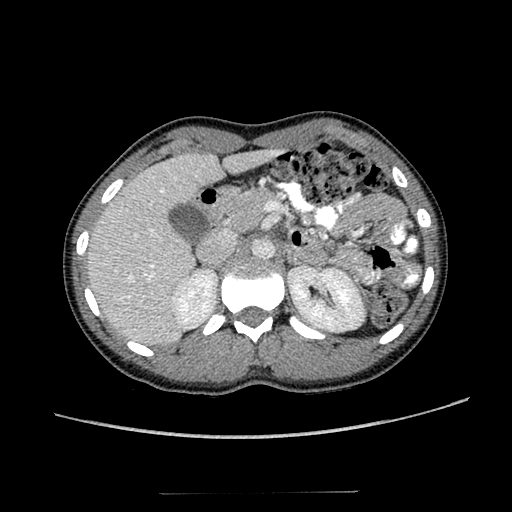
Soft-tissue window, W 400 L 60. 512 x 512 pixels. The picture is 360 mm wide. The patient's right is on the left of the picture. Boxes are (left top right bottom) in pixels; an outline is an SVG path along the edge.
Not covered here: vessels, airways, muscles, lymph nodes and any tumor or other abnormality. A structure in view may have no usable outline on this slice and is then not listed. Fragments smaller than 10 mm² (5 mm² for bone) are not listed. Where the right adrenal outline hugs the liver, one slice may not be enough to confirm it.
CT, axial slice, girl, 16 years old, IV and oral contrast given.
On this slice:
Liver at outline M277 148L284 150L249 167L227 171L219 178L202 183L186 198L165 210L167 224L186 243L192 257L190 267L171 292V310L179 335L170 343L158 345L140 343L123 335L100 305L88 272L90 237L112 200L143 171L176 156L207 152L214 154L220 163L234 154Z. Gallbladder at (168 201 216 243). Right kidney: (172 267 218 331). The duodenum is at (194 184 238 212). Stomach: (229 178 244 190). The pancreas is at outline M258 190H268L274 195L275 198L268 199L263 203L262 210L264 216L256 226L247 231H240L234 227L229 219L230 210L244 197Z. Vertebral canal: (242 306 263 327). Large bowel: outline M323 140L337 142L372 159L387 175L389 187L381 191L357 188L337 201L314 204L307 199L298 179H273L266 171V164L276 156Z; (368 281 409 328). The small bowel is at outline M278 182L298 183L304 199L312 206L339 203L356 191L365 195L386 194L401 201L407 207L412 223L411 247L422 266L419 283L412 289H403L387 279L359 283L342 267L332 264L317 267L290 255L284 249L286 232L291 223L298 222V218L287 194L276 185Z. The left kidney is at outline M298 265H308L319 270L330 266L348 274L359 288L365 302L366 318L363 324L354 330L331 332L308 322L295 307L287 283L288 272Z. Bone: (76 231 88 254); outline M87 288L91 291L96 299L95 300L99 310L98 315H96L91 310L86 301L84 291Z; outline M119 179L122 181V184L119 189L109 201L103 202L101 199L104 192L113 182Z; outline M131 341L144 345L152 351V354L150 356H145L131 350L127 345L128 342Z; outline M215 314L222 316L224 320L215 331L206 335L204 334L203 329L209 321V319Z; (221 273 284 312); outline M268 317L272 319L271 327L263 332L255 341L244 333L238 332L234 325L235 321H240L251 328H255Z; outline M292 317H295L303 324L316 330L324 336L320 339L304 337L297 332L290 323Z; outline M398 324H401L403 326L399 334L392 340L386 343H381L379 340L380 338Z; (392 167 407 187); (412 238 417 248); (417 209 430 226); (422 267 434 293). Body surface (skin): outline M322 110L347 114L381 133L420 174L439 206L447 238V275L439 307L419 342L379 377L356 387L325 393H292L254 385L213 397L187 395L156 389L119 371L100 354L81 329L64 286L62 256L66 231L89 188L133 143L173 120L208 116L259 124Z.